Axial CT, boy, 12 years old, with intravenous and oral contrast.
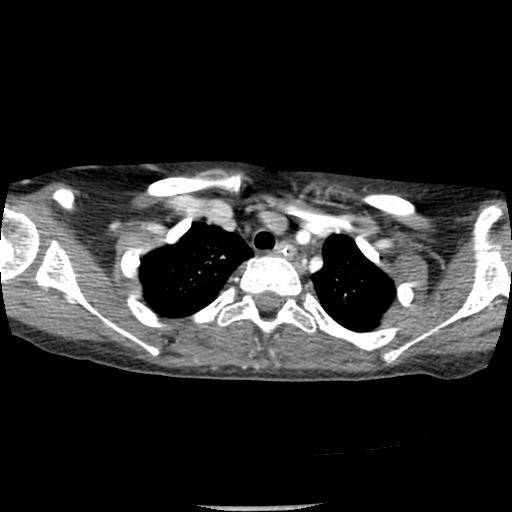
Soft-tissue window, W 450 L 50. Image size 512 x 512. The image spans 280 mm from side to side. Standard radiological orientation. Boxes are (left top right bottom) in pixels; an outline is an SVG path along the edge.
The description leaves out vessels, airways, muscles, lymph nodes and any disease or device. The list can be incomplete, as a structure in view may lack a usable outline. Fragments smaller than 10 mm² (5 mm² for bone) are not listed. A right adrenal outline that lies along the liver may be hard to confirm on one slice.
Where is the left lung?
Outline M333 234L350 238L360 252L393 282L394 298L377 325L368 331H354L336 321L322 306L314 287L312 275L324 264L322 247Z.
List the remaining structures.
Right lung: outline M195 224L215 226L237 234L252 255L230 273L212 301L188 315L170 317L156 311L146 300L140 279L141 261L150 252L177 244Z
Spinal canal: (257 291 278 312)
Esophagus: (280 246 290 257)
Bones: (0 208 39 282); outline M52 241H55L68 256L72 271L77 274L75 279L79 290L90 306L103 318L117 327L146 345L156 348L158 350L157 354L154 355L138 342L107 325L98 315L91 312L77 300L73 303L68 301L65 292L52 286H42L38 284L35 277Z; (53 188 73 207); outline M138 248L148 249L141 252L138 255L139 263L134 269V274L131 277H129L123 273L120 264L123 256L129 249Z; outline M132 294L137 296L135 298L137 302L144 305L154 315L155 321L158 324H160L159 326H148L142 323L137 318L128 305V300Z; outline M233 176H239L240 179L237 190L222 183H208L199 189L193 191H185L182 193H176L170 196L154 195L149 191L150 186L154 182L168 178H199L207 180L209 182H222Z; (163 222 190 242); outline M230 288L234 290L233 299L224 307L241 302L244 296L248 295L254 302L259 319L264 322L274 323L278 312L289 299L294 300L298 307L312 317L313 314L304 306L306 295L309 294L328 316L350 332L363 334L388 328L396 329L388 342L368 350L349 339L328 333L321 329L317 322L315 330L312 332L285 321L275 322L272 327L265 330L251 318L238 319L226 325H220L218 317L221 309L212 320L199 322L196 314Z; (240 257 300 295); (355 236 379 263); (367 195 412 215); outline M491 206L498 208L501 213L487 228L483 242L493 246L488 250L489 252L493 250L499 252L500 259L506 267L509 280V290L507 295L498 293L487 305L480 310L438 327L428 335L412 343L394 359L389 361L386 360L384 357L385 354L397 350L420 336L427 334L444 323L463 307L473 289L476 268L479 261L476 257L475 245L477 242V236L475 233V225L480 214L486 208Z; (397 282 415 306)
Skin surface: outline M202 160L457 183L496 191L510 211L511 283L510 302L488 360L477 371L453 379L423 375L361 381L200 379L138 373L61 356L33 345L14 331L1 301L0 282L1 209L14 185L27 178L74 166Z